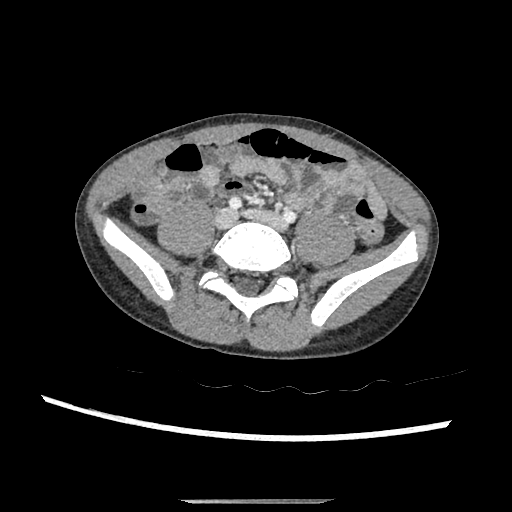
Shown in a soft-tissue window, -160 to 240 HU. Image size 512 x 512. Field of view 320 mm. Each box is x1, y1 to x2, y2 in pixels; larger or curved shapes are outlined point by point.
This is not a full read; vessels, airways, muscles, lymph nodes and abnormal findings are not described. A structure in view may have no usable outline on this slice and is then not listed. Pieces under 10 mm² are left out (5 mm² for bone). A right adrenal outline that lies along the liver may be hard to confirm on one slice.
Transverse CT slice, boy, 10 years old, IV contrast given.
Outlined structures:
[{"structure": "small intestine", "location": ["outline [263, 127, 279, 128, 307, 145, 356, 160, 385, 202, 385, 219, 379, 217, 365, 195, 360, 195, 351, 206, 351, 219, 329, 207, 296, 211, 278, 195, 270, 179, 259, 172, 246, 177, 256, 191, 253, 195, 243, 193, 229, 197, 222, 206, 187, 200, 164, 213, 149, 205, 144, 187, 132, 186, 149, 167, 182, 143, 232, 140]"]},
{"structure": "large intestine", "location": ["x1=130 y1=187 x2=160 y2=227", "x1=352 y1=196 x2=385 y2=245"]},
{"structure": "bones", "location": ["outline [108, 219, 159, 264, 172, 290, 172, 295, 169, 299, 162, 298, 156, 292, 145, 274, 135, 262, 105, 239, 103, 230]", "outline [210, 271, 215, 272, 217, 274, 217, 278, 221, 278, 238, 294, 244, 297, 256, 298, 269, 293, 273, 289, 277, 280, 281, 277, 288, 277, 295, 282, 297, 287, 297, 295, 291, 300, 275, 301, 260, 306, 249, 317, 247, 317, 245, 313, 234, 305, 224, 294, 204, 287, 203, 284, 200, 285, 199, 282, 202, 276]", "outline [248, 222, 268, 226, 277, 232, 287, 247, 290, 254, 289, 259, 271, 269, 250, 270, 231, 266, 214, 251, 213, 249, 217, 243, 230, 229, 238, 224]", "outline [412, 231, 414, 232, 416, 243, 417, 259, 415, 261, 388, 270, 361, 285, 348, 295, 320, 326, 312, 322, 311, 314, 313, 309, 333, 284, 344, 276, 372, 266, 385, 259]"]},
{"structure": "skin surface", "location": ["outline [233, 113, 306, 118, 335, 128, 386, 160, 427, 199, 435, 215, 438, 232, 433, 266, 409, 313, 375, 344, 349, 355, 314, 359, 267, 359, 196, 347, 131, 317, 108, 297, 94, 279, 80, 250, 75, 228, 78, 200, 93, 174, 118, 152, 145, 138, 203, 118]"]}]